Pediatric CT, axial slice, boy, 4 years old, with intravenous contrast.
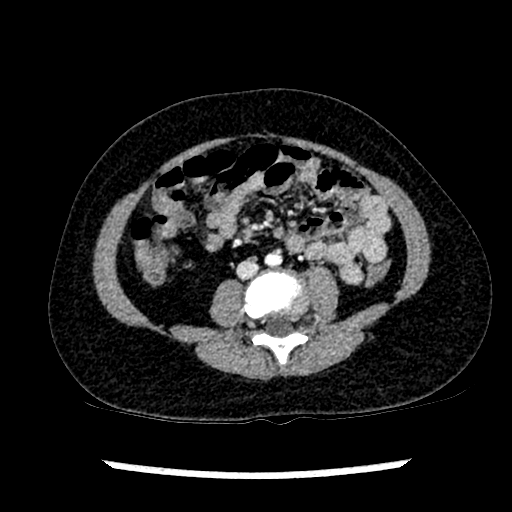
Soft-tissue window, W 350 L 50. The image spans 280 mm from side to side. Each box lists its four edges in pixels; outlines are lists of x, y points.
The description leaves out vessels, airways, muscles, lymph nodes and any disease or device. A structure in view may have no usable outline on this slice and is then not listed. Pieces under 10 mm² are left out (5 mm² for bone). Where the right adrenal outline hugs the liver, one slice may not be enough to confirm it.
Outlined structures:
- Small intestine: outline (267, 141) (301, 146) (328, 162) (348, 167) (387, 202) (391, 213) (391, 227) (384, 236) (389, 249) (387, 255) (377, 262) (367, 260) (361, 252) (354, 256) (365, 274) (359, 284) (346, 283) (339, 276) (337, 267) (325, 259) (308, 259) (303, 253) (285, 249) (283, 239) (317, 201) (315, 192) (304, 183) (294, 183) (277, 195) (262, 192) (249, 195) (238, 212) (235, 234) (215, 251) (204, 248) (207, 238) (205, 211) (198, 192) (185, 200) (185, 207) (195, 214) (197, 225) (171, 238) (155, 237) (151, 187) (160, 173) (205, 150) (246, 148)
- Large intestine: outline (142, 215) (146, 215) (152, 220) (152, 233) (156, 240) (171, 242) (179, 245) (181, 248) (179, 256) (169, 265) (165, 282) (158, 287) (148, 285) (139, 274) (134, 263) (134, 245) (129, 236) (129, 228) (133, 221); outline (390, 258) (391, 263) (386, 275) (373, 286) (367, 288) (365, 286) (365, 282) (367, 277) (366, 267) (368, 264) (379, 264)
- Bones: left=244, top=272, right=300, bottom=318; outline (261, 333) (265, 333) (277, 338) (284, 338) (292, 333) (300, 333) (306, 336) (307, 340) (303, 343) (295, 345) (288, 352) (285, 363) (282, 364) (280, 363) (274, 351) (269, 346) (265, 344) (254, 344) (252, 341) (253, 337)
- Skin surface: outline (264, 88) (315, 92) (360, 109) (392, 133) (436, 180) (470, 224) (487, 261) (491, 311) (481, 344) (466, 367) (443, 388) (421, 400) (382, 413) (280, 416) (243, 423) (186, 423) (141, 417) (113, 409) (92, 397) (75, 380) (62, 361) (50, 330) (50, 284) (74, 198) (105, 150) (147, 116) (189, 98)